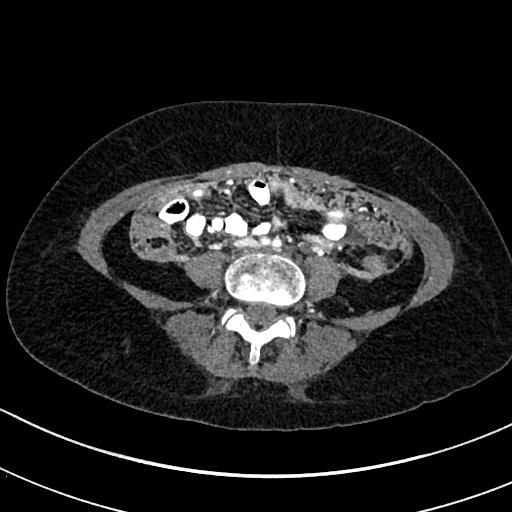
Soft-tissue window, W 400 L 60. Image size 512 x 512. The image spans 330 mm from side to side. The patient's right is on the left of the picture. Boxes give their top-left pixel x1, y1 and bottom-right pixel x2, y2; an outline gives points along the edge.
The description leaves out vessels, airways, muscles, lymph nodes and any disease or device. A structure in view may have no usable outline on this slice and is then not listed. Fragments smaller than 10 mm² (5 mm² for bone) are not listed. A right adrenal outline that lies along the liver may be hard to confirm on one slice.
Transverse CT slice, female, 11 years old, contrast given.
Structures:
Large intestine: outline [147, 217, 163, 223, 168, 228, 169, 232, 167, 236, 153, 237, 150, 240, 150, 244, 148, 246, 144, 246, 138, 242, 138, 228, 141, 221]; outline [371, 255, 377, 256, 382, 261, 384, 266, 381, 269, 370, 270, 362, 265, 362, 259, 366, 256]
Small intestine: outline [195, 187, 210, 190, 211, 197, 208, 200, 189, 200, 190, 216, 198, 212, 206, 217, 206, 222, 209, 224, 216, 216, 225, 217, 237, 212, 248, 223, 248, 228, 251, 229, 260, 222, 270, 220, 275, 215, 287, 221, 287, 229, 270, 232, 265, 235, 245, 236, 235, 236, 224, 231, 208, 233, 204, 229, 199, 236, 195, 236, 184, 229, 183, 221, 167, 224, 158, 218, 160, 209, 168, 201, 187, 193]; outline [264, 175, 272, 175, 290, 182, 301, 192, 321, 197, 328, 207, 342, 210, 345, 213, 347, 224, 344, 238, 331, 248, 326, 248, 302, 238, 301, 235, 306, 233, 319, 234, 326, 220, 315, 210, 287, 204, 280, 191, 272, 192, 270, 201, 267, 204, 258, 204, 248, 193, 246, 184, 254, 178]
Bones: outline [229, 309, 235, 310, 232, 314, 233, 316, 236, 314, 241, 314, 250, 328, 256, 332, 262, 332, 266, 330, 280, 319, 285, 322, 286, 318, 290, 317, 292, 318, 295, 327, 294, 334, 291, 334, 288, 337, 276, 336, 263, 343, 259, 348, 258, 359, 254, 363, 252, 363, 250, 360, 251, 343, 244, 339, 239, 332, 228, 329, 226, 327, 226, 324, 230, 319, 229, 317, 222, 323, 222, 318]; outline [259, 251, 266, 251, 286, 258, 299, 269, 303, 275, 304, 288, 303, 293, 296, 301, 288, 305, 248, 301, 235, 297, 228, 290, 226, 272, 229, 268, 244, 255]
Skin surface: outline [205, 100, 308, 102, 354, 108, 398, 122, 446, 154, 472, 184, 510, 248, 510, 364, 476, 385, 399, 417, 357, 427, 279, 433, 234, 432, 137, 411, 93, 394, 37, 362, 16, 338, 6, 309, 10, 263, 32, 214, 64, 172, 111, 131, 154, 110]